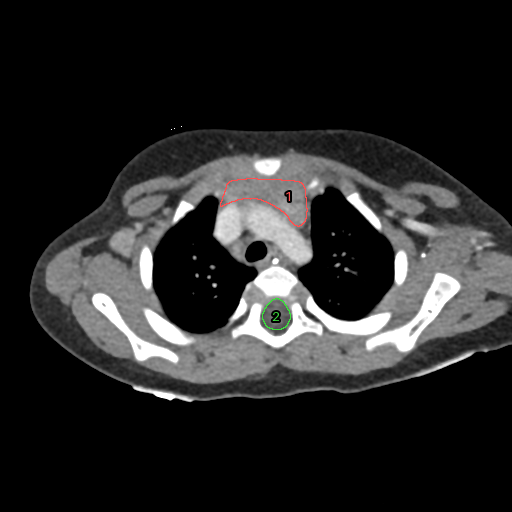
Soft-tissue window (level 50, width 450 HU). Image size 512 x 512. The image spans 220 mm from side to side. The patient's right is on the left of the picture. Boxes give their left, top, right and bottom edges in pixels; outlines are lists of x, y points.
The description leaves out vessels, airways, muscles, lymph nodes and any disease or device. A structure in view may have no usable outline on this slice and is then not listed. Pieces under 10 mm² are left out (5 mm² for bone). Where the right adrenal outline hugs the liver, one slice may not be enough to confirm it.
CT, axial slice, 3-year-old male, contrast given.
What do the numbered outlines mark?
1: thymus
2: spinal canal
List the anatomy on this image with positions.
Right lung: outline (206, 198) (215, 201) (212, 238) (235, 262) (251, 268) (253, 276) (243, 286) (237, 305) (223, 324) (207, 331) (191, 331) (167, 313) (154, 286) (154, 259) (166, 235)
Thymus: outline (246, 178) (281, 179) (301, 182) (305, 188) (306, 197) (307, 211) (305, 221) (299, 226) (294, 225) (278, 208) (256, 198) (238, 199) (220, 206) (226, 184) (231, 180)
Spinal canal: left=262, top=298, right=290, bottom=329
Esophagus: left=263, top=250, right=288, bottom=266
Left lung: outline (327, 185) (338, 187) (348, 201) (388, 237) (394, 250) (394, 277) (389, 291) (370, 314) (357, 320) (341, 320) (327, 314) (316, 304) (297, 275) (298, 269) (312, 256) (307, 233) (311, 201)
Bones: outline (97, 293) (105, 294) (110, 298) (124, 323) (137, 337) (146, 342) (171, 351) (177, 356) (177, 361) (174, 362) (164, 357) (155, 355) (150, 356) (144, 360) (137, 359) (128, 337) (93, 304) (92, 298); left=140, top=247, right=152, bottom=288; outline (146, 309) (149, 309) (156, 313) (174, 326) (186, 338) (190, 339) (191, 341) (185, 344) (178, 344) (163, 338) (150, 325) (144, 312); left=174, top=201, right=192, bottom=221; left=232, top=298, right=246, bottom=319; outline (255, 303) (261, 305) (259, 314) (260, 325) (273, 336) (280, 336) (284, 334) (291, 325) (293, 321) (291, 307) (294, 303) (297, 303) (300, 306) (303, 314) (308, 319) (321, 326) (321, 333) (318, 334) (314, 331) (305, 331) (278, 347) (275, 347) (253, 335) (245, 333) (234, 337) (232, 332) (243, 325) (248, 319) (250, 310); left=254, top=160, right=279, bottom=174; left=254, top=266, right=297, bottom=296; outline (309, 297) (311, 297) (314, 303) (327, 315) (336, 320) (344, 322) (356, 322) (376, 314) (386, 312) (390, 315) (385, 324) (373, 333) (342, 333) (328, 328) (317, 316) (307, 308) (306, 302); outline (353, 193) (356, 193) (358, 195) (362, 203) (378, 219) (380, 223) (379, 228) (377, 228) (347, 198) (349, 195); outline (437, 273) (452, 277) (460, 286) (442, 306) (436, 316) (420, 332) (413, 346) (406, 351) (401, 351) (394, 343) (386, 342) (368, 349) (366, 342) (370, 338) (400, 328) (409, 323) (417, 315); left=395, top=251, right=407, bottom=284
Skin surface: outline (206, 128) (360, 130) (398, 142) (455, 177) (510, 218) (510, 346) (364, 391) (317, 391) (269, 398) (201, 401) (169, 399) (140, 391) (98, 371) (67, 351) (45, 331) (32, 308) (30, 285) (40, 256) (58, 235) (103, 199) (122, 169) (139, 152) (167, 136)